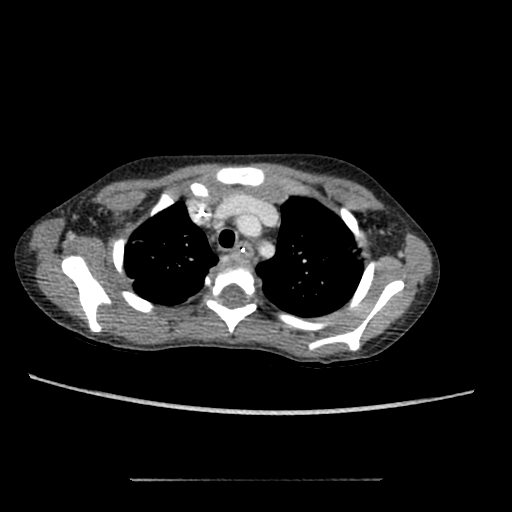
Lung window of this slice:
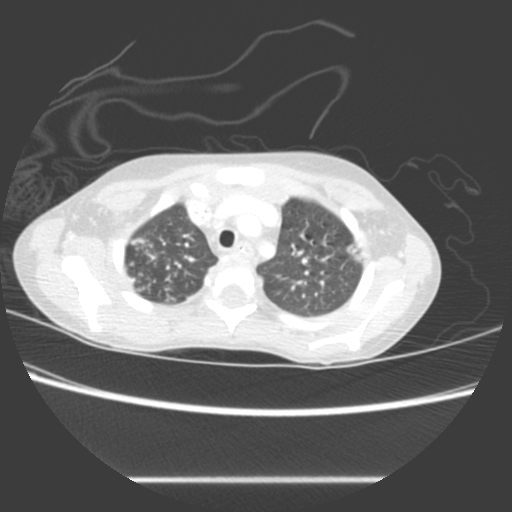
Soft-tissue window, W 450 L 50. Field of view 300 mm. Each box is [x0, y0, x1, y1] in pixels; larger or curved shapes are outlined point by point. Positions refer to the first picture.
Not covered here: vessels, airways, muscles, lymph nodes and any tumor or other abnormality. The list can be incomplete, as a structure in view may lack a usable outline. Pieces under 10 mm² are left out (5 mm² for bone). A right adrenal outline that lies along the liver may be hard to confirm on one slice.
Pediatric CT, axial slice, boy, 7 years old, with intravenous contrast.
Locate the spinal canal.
Outline 234,284 239,286 245,292 246,301 241,306 229,308 221,303 219,299 219,294 224,287.
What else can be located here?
- Right lung: outline 177,202 183,203 189,219 203,232 217,261 207,270 200,289 185,300 174,304 156,303 136,292 134,279 126,272 124,253 135,230
- Left lung: outline 292,196 315,200 334,213 351,233 352,251 363,267 348,300 322,315 304,317 281,309 266,296 262,279 256,272 256,267 276,252 282,222 281,208
- Esophagus: [234, 241, 254, 257]
- Bones: outline 70,256 79,256 84,261 92,277 101,286 110,300 109,303 100,303 96,308 96,321 100,326 99,331 93,331 90,327 87,316 79,300 78,288 74,281 62,269 62,262; [113, 240, 123, 271]; outline 123,292 130,292 139,298 145,300 151,305 151,308 147,312 136,309 128,303 123,295; [151, 194, 173, 214]; [191, 183, 206, 193]; outline 208,300 213,300 228,309 240,308 248,304 254,304 255,309 241,319 234,326 232,331 230,331 225,321 207,305 206,302; outline 238,268 243,268 247,270 253,278 253,292 251,294 248,294 238,284 231,282 224,286 218,294 214,295 213,287 215,285 215,280 218,275 228,270 234,270; outline 247,167 261,170 266,178 266,181 263,184 234,184 231,182 224,183 220,181 217,177 218,172 224,168; outline 282,315 291,316 305,322 323,325 318,329 303,329 286,323 281,318; outline 396,280 402,281 404,286 398,292 395,293 369,319 360,336 359,345 356,349 351,349 348,344 343,341 322,344 312,349 309,347 311,343 318,340 352,332 356,329 373,309 384,288 389,283; [340, 208, 360, 235]; outline 371,263 374,264 373,276 367,292 356,306 351,307 350,306 352,300 362,279 362,276 366,268
- Skin surface: outline 287,152 320,154 358,167 402,207 426,234 435,250 439,275 430,302 394,343 374,356 337,363 307,363 251,349 182,347 147,352 123,351 83,337 54,322 35,304 20,281 15,251 23,233 41,216 119,166 163,155